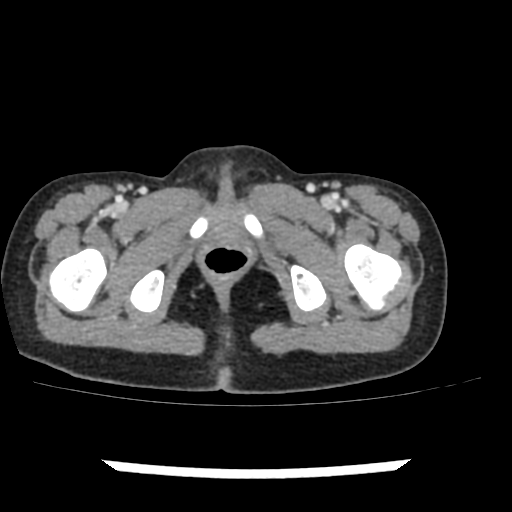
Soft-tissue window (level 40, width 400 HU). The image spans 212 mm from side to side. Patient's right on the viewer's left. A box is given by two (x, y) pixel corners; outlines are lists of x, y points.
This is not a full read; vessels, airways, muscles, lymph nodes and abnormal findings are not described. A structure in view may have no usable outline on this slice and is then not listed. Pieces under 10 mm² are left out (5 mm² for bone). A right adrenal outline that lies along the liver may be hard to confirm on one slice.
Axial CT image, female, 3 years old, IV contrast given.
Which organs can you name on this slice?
Rectum, right proximal femur and left proximal femur.
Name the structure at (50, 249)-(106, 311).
Right proximal femur.
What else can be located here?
Rectum: (195, 242)-(256, 280)
Left proximal femur: (344, 244)-(401, 303)
Other bones: (130, 270)-(164, 312); (190, 218)-(207, 237); (244, 214)-(262, 235); (290, 265)-(325, 310); (369, 301)-(384, 309)
Skin surface: outline (224, 145) (255, 147) (303, 171) (345, 172) (387, 180) (405, 188) (422, 202) (443, 243) (447, 299) (440, 333) (418, 363) (387, 378) (338, 389) (239, 396) (155, 391) (85, 381) (48, 367) (23, 352) (1, 305) (4, 298) (0, 266) (1, 247) (28, 201) (45, 185) (71, 174) (96, 171) (155, 174) (171, 168) (198, 150)